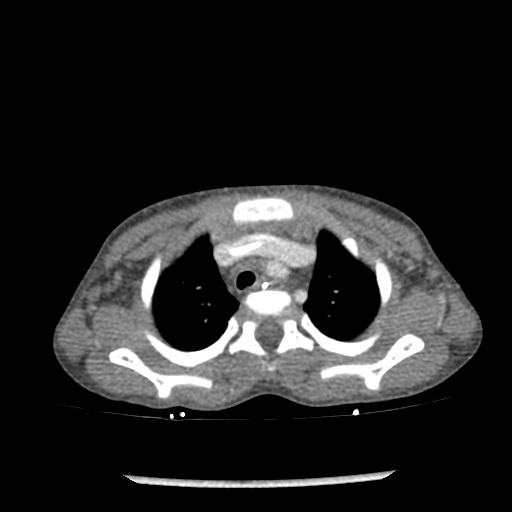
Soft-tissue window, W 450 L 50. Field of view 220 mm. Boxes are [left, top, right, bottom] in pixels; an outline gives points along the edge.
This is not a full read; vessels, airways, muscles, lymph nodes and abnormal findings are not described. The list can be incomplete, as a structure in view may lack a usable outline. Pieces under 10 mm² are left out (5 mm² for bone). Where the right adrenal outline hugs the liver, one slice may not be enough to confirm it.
Axial CT, male aged 2, with intravenous and oral contrast.
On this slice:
[{"structure": "spinal canal", "location": ["outline 265,319 273,319 277,321 281,327 281,336 279,340 273,344 265,344 261,342 256,336 257,326"]},
{"structure": "right lung", "location": ["outline 205,235 219,275 238,305 218,338 201,349 189,351 173,346 161,334 154,319 152,299 163,271 195,240"], "area": "11.9 cm²"},
{"structure": "left lung", "location": ["outline 323,230 330,232 352,257 375,276 379,293 377,312 367,326 350,339 336,339 323,333 304,310 318,256 317,240"], "area": "10.1 cm²"},
{"structure": "thymus", "location": ["[244, 222, 296, 233]"]},
{"structure": "esophagus", "location": ["[258, 276, 278, 289]"]},
{"structure": "bones", "location": ["outline 120,348 127,348 133,352 145,366 157,374 196,376 209,380 211,385 210,387 204,387 193,384 177,384 170,389 170,392 166,397 160,397 155,384 150,379 129,367 114,363 110,360 110,353", "[142, 259, 159, 306]", "outline 232,318 237,323 237,330 229,338 221,352 193,366 180,365 171,361 158,351 147,337 147,335 149,334 168,347 180,352 197,352 211,346 219,340 228,328 229,322", "outline 246,321 251,321 255,324 254,338 264,352 261,355 244,349 233,352 230,352 229,350 230,346 241,336 243,332 243,325", "outline 265,198 282,199 287,202 291,207 291,217 268,220 259,219 256,221 236,221 234,219 233,213 238,203 247,200", "outline 264,290 284,292 288,296 290,301 277,314 258,313 246,303 246,299 251,293 260,292", "[268, 365, 273, 370]", "outline 287,320 293,320 296,324 296,329 304,337 312,341 313,343 311,349 296,347 287,349 283,352 279,352 277,350 284,336 284,322", "outline 304,315 307,316 312,325 320,333 338,342 354,343 361,342 374,336 376,336 376,338 373,341 373,343 364,351 352,356 330,351 323,348 314,337 303,327 301,321", "outline 407,334 411,334 419,338 423,342 422,349 405,357 386,370 382,374 376,389 369,388 366,385 364,378 358,374 344,373 326,378 323,378 321,375 323,370 333,366 374,364 382,360 392,346 401,337", "[343, 238, 357, 255]", "[376, 261, 391, 302]"]},
{"structure": "skin surface", "location": ["outline 254,184 319,184 341,188 380,200 408,216 425,235 475,309 481,335 470,358 450,377 417,395 385,403 343,407 310,407 278,397 259,397 221,411 193,411 181,405 148,409 107,399 77,383 58,360 54,334 74,291 110,233 135,212 166,198 210,188"]}]